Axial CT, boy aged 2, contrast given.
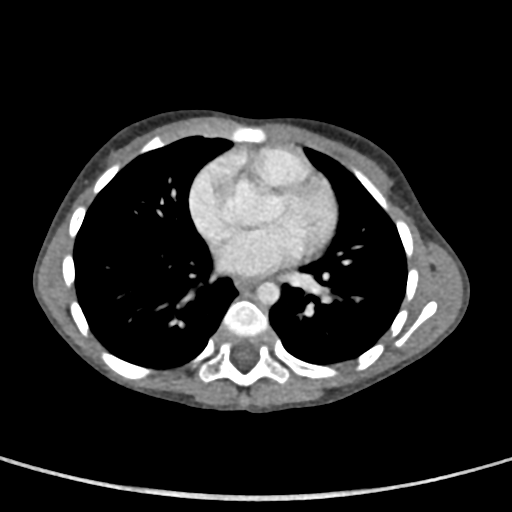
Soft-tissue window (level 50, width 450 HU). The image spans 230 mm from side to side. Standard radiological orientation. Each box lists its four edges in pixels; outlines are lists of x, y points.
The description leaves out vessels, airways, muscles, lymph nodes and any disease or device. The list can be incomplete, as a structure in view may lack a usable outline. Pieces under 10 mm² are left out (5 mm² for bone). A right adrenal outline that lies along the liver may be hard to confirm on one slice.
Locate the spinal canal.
At left=229, top=341, right=259, bottom=371.
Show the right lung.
Outline (192, 136) (222, 138) (231, 143) (195, 174) (187, 195) (187, 207) (211, 258) (207, 281) (211, 284) (219, 278) (228, 278) (237, 294) (198, 354) (180, 365) (147, 367) (115, 355) (92, 332) (76, 292) (74, 244) (89, 207) (125, 166) (142, 154) with a hole (192, 287) (196, 288) (195, 296) (177, 308) (177, 303) with a hole (174, 314) (184, 322) (183, 328) (168, 325).
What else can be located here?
Left lung: outline (307, 150) (323, 154) (342, 166) (385, 213) (401, 242) (407, 275) (397, 311) (373, 344) (354, 357) (326, 363) (307, 361) (292, 354) (270, 322) (270, 311) (286, 287) (299, 289) (310, 298) (296, 314) (300, 320) (314, 316) (315, 298) (326, 305) (343, 299) (329, 284) (331, 274) (328, 271) (323, 271) (317, 279) (304, 270) (327, 254) (338, 233) (342, 213) (340, 200) (330, 180) (310, 160)
Heart: outline (268, 144) (296, 149) (328, 183) (337, 210) (335, 227) (320, 251) (293, 267) (264, 276) (230, 273) (218, 267) (194, 221) (190, 192) (198, 174) (214, 159) (241, 146)
Esophagus: left=240, top=277, right=262, bottom=288
Bones: left=62, top=257, right=73, bottom=283; left=70, top=208, right=84, bottom=234; left=72, top=304, right=87, bottom=333; left=95, top=167, right=116, bottom=190; outline (106, 354) (109, 354) (125, 362) (143, 368) (146, 371) (146, 373) (138, 378) (125, 377) (116, 372) (106, 363) (104, 360) (104, 355); left=145, top=138, right=161, bottom=149; left=200, top=343, right=213, bottom=357; outline (224, 345) (229, 347) (230, 363) (240, 373) (248, 373) (259, 361) (260, 350) (265, 348) (269, 357) (287, 371) (287, 378) (283, 382) (280, 382) (268, 376) (262, 376) (248, 384) (237, 383) (227, 377) (216, 377) (207, 381) (204, 380) (200, 375) (201, 370) (205, 367) (206, 362) (212, 364) (217, 360) (220, 350); left=225, top=302, right=266, bottom=335; left=233, top=128, right=263, bottom=141; outline (278, 342) (293, 357) (308, 364) (326, 367) (330, 369) (333, 373) (326, 377) (309, 377) (297, 373) (276, 354) (275, 345); outline (358, 174) (364, 176) (380, 193) (384, 200) (384, 204) (381, 204) (366, 188) (359, 179); left=359, top=345, right=382, bottom=368; left=392, top=312, right=406, bottom=333; left=398, top=222, right=412, bottom=253; outline (430, 302) (433, 302) (436, 306) (434, 312) (414, 328) (401, 344) (398, 344) (398, 341) (412, 328) (424, 307); left=407, top=271, right=417, bottom=297
Skin surface: outline (190, 109) (256, 118) (317, 120) (352, 131) (382, 149) (403, 173) (428, 218) (464, 268) (468, 300) (455, 328) (414, 362) (360, 391) (321, 405) (269, 412) (205, 409) (161, 399) (128, 388) (85, 361) (54, 328) (35, 293) (34, 269) (46, 234) (70, 187) (108, 140) (145, 118)